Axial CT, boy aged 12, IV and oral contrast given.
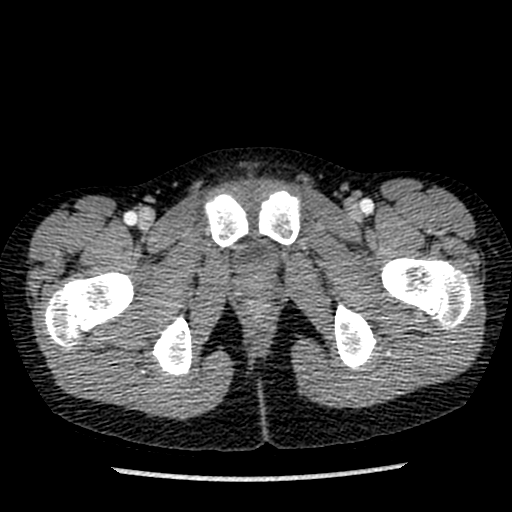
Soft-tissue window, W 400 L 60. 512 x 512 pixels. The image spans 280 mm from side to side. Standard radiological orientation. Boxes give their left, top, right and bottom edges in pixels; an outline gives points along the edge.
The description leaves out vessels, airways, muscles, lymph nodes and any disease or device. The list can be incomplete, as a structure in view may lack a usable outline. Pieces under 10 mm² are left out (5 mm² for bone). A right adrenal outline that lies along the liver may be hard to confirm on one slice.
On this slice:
| Label | Position |
|---|---|
| Right proximal femur | outline (109, 273) (122, 274) (130, 280) (133, 292) (127, 305) (101, 323) (87, 330) (80, 329) (73, 347) (60, 345) (46, 324) (46, 306) (51, 297) (67, 284) |
| Urinary bladder | left=233, top=239, right=279, bottom=281 |
| Rectum | left=242, top=296, right=274, bottom=328 |
| Prostate | left=243, top=282, right=270, bottom=294 |
| Left proximal femur | outline (398, 259) (444, 262) (464, 275) (469, 285) (470, 303) (460, 322) (449, 327) (444, 326) (432, 313) (400, 299) (385, 287) (382, 270) (389, 262) |
| Other bones | left=152, top=317, right=192, bottom=375; left=205, top=194, right=248, bottom=247; left=259, top=191, right=299, bottom=244; left=334, top=305, right=376, bottom=368 |
| Skin surface | outline (244, 147) (298, 150) (363, 172) (413, 170) (436, 173) (466, 185) (488, 205) (510, 235) (510, 299) (489, 359) (471, 393) (459, 407) (418, 427) (357, 443) (314, 449) (264, 447) (233, 453) (181, 451) (131, 443) (79, 427) (50, 407) (26, 368) (1, 298) (1, 245) (18, 222) (36, 204) (61, 192) (90, 186) (136, 184) (202, 154) |